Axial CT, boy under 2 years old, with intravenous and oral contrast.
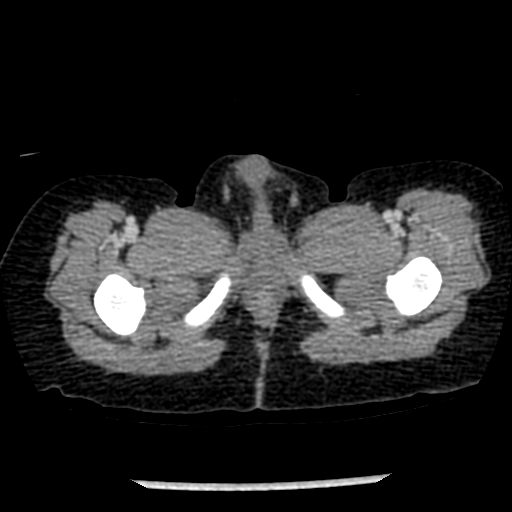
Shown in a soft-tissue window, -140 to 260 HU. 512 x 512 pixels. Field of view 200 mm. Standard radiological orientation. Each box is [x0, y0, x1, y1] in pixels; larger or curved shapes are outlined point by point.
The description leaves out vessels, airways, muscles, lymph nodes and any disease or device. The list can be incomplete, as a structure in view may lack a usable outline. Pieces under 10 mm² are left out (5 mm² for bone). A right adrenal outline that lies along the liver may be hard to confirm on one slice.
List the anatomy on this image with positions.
- Right proximal femur: [93, 274, 145, 336]
- Left proximal femur: [385, 256, 442, 315]
- Other bones: outline 224,275 229,279 230,284 228,286 228,291 221,301 221,303 206,321 196,326 189,325 185,321 186,315 209,294 217,281; outline 305,275 310,276 320,289 342,308 343,313 341,315 336,317 330,316 316,306 306,294 302,285 301,279
- Skin surface: outline 230,154 259,154 317,176 324,181 329,196 335,201 345,196 348,184 356,175 385,166 455,160 477,166 494,177 501,187 505,203 511,241 511,270 499,332 477,381 446,393 418,393 400,399 353,405 250,411 221,409 200,413 159,413 106,407 88,399 66,396 57,389 38,388 25,365 10,325 0,270 1,257 29,208 56,184 77,176 97,174 162,180 174,189 177,202 186,206 194,199 204,171 218,158